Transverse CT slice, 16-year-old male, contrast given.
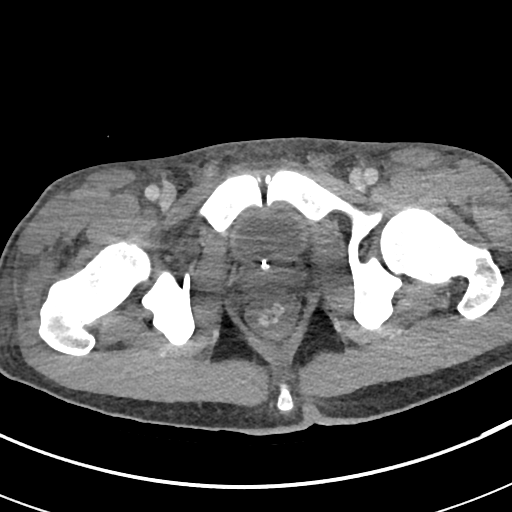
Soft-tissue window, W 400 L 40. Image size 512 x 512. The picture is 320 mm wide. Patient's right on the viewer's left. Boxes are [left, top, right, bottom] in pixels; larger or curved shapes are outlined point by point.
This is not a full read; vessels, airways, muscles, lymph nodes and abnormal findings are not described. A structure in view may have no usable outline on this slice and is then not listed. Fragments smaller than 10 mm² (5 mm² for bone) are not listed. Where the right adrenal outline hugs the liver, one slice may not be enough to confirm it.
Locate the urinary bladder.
Outline 262,208 286,209 300,218 305,229 306,240 298,255 291,259 249,262 234,253 231,247 231,236 236,218 244,211.
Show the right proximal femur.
Outline 119,243 133,244 146,254 149,260 148,276 138,281 110,310 80,324 80,328 94,339 87,353 76,355 55,349 39,333 41,311 51,287 79,273 106,247.
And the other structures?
Rectum: [245, 298, 299, 342]
Left proximal femur: outline 409,209 429,213 465,243 489,253 499,270 502,284 495,302 481,315 468,317 458,309 470,282 467,275 457,274 432,282 405,272 395,273 389,268 380,246 382,234 394,216
Other bones: outline 164,272 169,273 180,288 183,287 185,275 189,275 189,303 194,321 194,329 187,341 179,346 171,343 153,324 153,312 142,303 143,297; outline 244,174 250,175 256,179 259,178 257,185 261,196 261,205 248,205 238,213 223,231 218,231 200,210 219,185 228,178; outline 284,170 308,177 368,216 381,214 379,221 357,244 357,258 361,264 375,258 389,274 401,282 391,298 392,312 378,329 365,328 353,313 354,282 348,254 352,216 335,208 318,220 313,220 286,200 277,199 268,204 266,176 271,178; [278, 388, 292, 410]
Skin surface: outline 287,137 445,144 481,154 510,173 509,368 460,391 390,417 351,426 318,425 271,436 172,427 112,417 1,376 1,247 52,183 67,174 99,164 159,158 225,142